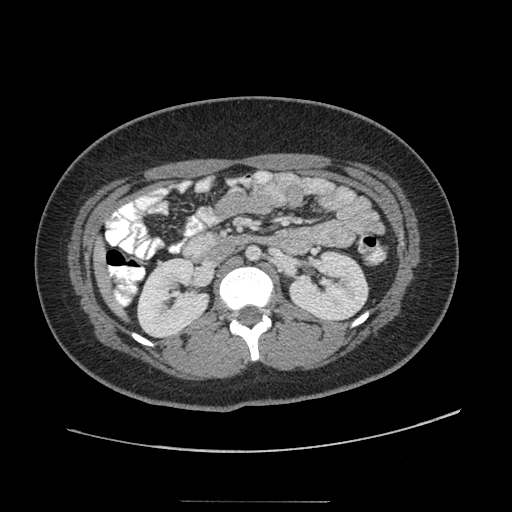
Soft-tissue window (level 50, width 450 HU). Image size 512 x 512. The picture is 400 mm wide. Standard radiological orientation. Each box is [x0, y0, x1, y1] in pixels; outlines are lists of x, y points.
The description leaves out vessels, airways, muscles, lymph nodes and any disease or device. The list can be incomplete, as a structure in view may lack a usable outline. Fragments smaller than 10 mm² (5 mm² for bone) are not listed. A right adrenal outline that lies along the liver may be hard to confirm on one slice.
Transverse CT slice, 16-year-old girl, with intravenous and oral contrast.
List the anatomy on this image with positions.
Liver: outline 99,234 104,244 104,259 107,274 111,285 112,295 116,302 125,312 130,322 124,321 114,313 104,301 98,287 93,264 93,250 96,237. Small intestine at outline 212,174 216,177 210,190 197,193 190,187 180,193 173,189 164,198 169,205 167,216 146,213 142,217 149,234 161,238 165,243 165,246 158,249 148,260 141,262 117,245 107,243 105,239 106,221 114,211 124,204 142,194 174,182 189,178 200,180; outline 260,170 323,178 367,197 380,216 384,233 360,233 344,247 313,244 304,253 286,253 282,250 285,238 276,233 278,230 329,222 337,216 334,210 321,207 310,194 297,209 277,207 269,213 240,213 227,217 192,234 178,254 168,251 169,245 183,237 186,219 198,208 213,205 228,189 230,186 225,178 241,177. The large intestine is at [106, 247, 144, 307]; [357, 235, 386, 266]. Right kidney: outline 173,258 185,259 193,266 192,280 183,283 179,287 179,292 182,295 206,293 208,302 204,310 181,330 164,337 155,337 148,334 140,324 138,302 151,273 160,264. The duodenum is at outline 203,231 213,233 221,237 277,236 280,237 283,241 280,245 271,245 261,242 222,245 214,249 201,260 193,261 187,258 183,254 182,250 185,244 191,238. Spinal canal: [237, 307, 261, 324]. Left kidney at outline 328,251 351,258 361,269 367,284 367,297 363,305 352,316 341,320 328,320 313,315 297,305 291,299 289,292 290,284 302,276 310,278 315,283 325,276 326,270 320,256. Skeleton: [132, 333, 152, 345]; [219, 267, 272, 309]; outline 264,315 269,318 271,324 264,332 260,334 258,338 259,357 253,360 251,358 249,348 245,340 241,336 233,333 230,330 230,324 232,320 235,320 251,330 256,324 262,320; [352, 312, 368, 326]. Outer skin contour at outline 234,96 278,96 338,106 377,122 407,143 435,176 451,209 458,252 453,293 438,326 409,360 394,371 353,389 297,403 250,405 214,413 146,403 91,377 56,340 42,310 34,272 40,220 66,169 106,133 157,110.